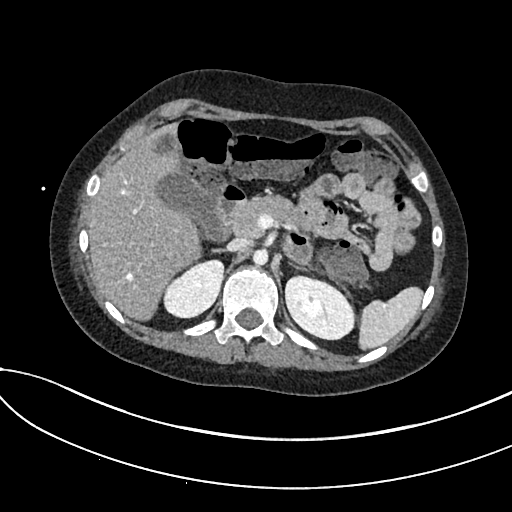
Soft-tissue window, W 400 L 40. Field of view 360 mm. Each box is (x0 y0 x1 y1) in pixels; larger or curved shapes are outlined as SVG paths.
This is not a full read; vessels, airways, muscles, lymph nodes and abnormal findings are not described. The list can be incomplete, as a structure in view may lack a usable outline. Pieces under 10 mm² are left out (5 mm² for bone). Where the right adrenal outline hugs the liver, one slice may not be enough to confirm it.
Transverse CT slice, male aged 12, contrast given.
Anatomy:
Liver at outline M176 121L175 133L164 131L150 141L149 151L152 154L167 156L175 152L180 159L178 170L164 171L156 179L153 193L162 204L195 224L202 254L167 283L152 317L147 321H136L110 302L98 284L88 235L90 204L104 174L115 162L141 139Z; 64.5 cm². Gallbladder: outline M166 133H171L174 136L177 142L176 148L173 151L165 154H157L153 152L151 150V144L153 139Z; outline M168 172H178L190 177L215 196L217 215L231 232L228 240L214 241L209 238L199 222L173 209L157 196L155 186L161 176Z; 15.0 cm². Right kidney: outline M212 259L221 261L224 267L219 290L212 304L201 313L191 317H178L170 313L164 305L165 291L170 283L197 264Z; 12.0 cm². Large intestine: outline M186 117L218 120L226 122L236 132L282 140L321 132L327 136V146L310 171L297 183L262 179L247 181L225 174L227 181L220 183L214 193L182 169L177 127Z; (197 224 208 241); outline M341 240L349 242L359 250L369 272L368 279L361 285H349L343 283L331 276L318 265L317 251Z; outline M352 138L361 140L365 149L383 152L396 160L399 165V170L396 175H379L374 183L368 187L365 179L356 169L343 172L337 170L331 161V154L338 144L344 140Z; 53.8 cm². Right adrenal gland at (210 248 227 252). Duodenum at outline M228 183L233 184L242 189L246 194V198L233 208L232 229L226 226L223 222L217 208L218 188L221 185Z; outline M287 231H297L304 234L309 239L313 252L307 264L299 265L285 255L283 251V239Z; 8.2 cm². The pancreas is at outline M266 195H276L289 200L293 204V221H280L268 213H262L255 221L257 226L264 232L261 237L252 239L235 236V208L244 201H257Z; 8.3 cm². The spinal canal is at outline M244 309H252L256 311L260 315L262 322L252 329H247L238 323L235 320V318L238 313Z. Left kidney: outline M294 276L322 280L345 296L354 316V324L348 334L340 339L329 340L317 337L297 324L285 301L286 283Z; 16.4 cm². The left adrenal gland is at outline M286 261H290L300 267L307 268L310 271H301Z. The small intestine is at outline M327 172L340 180L349 172L357 173L368 189L382 176L393 178L396 188L414 200L421 216V225L414 231L416 243L412 251L403 256L395 252L391 265L377 272L369 266L366 254L350 240L343 237L329 240L299 228L294 219L298 193Z with a hole M339 193L355 199L364 210L375 214L373 224L379 230L375 235L374 253L363 239L348 230L347 214L333 200Z; 34.9 cm². Spleen: outline M413 286L419 287L423 291V296L417 310L408 323L399 332L381 344L368 350L360 349L357 344L364 306L378 298L387 301L402 290Z; 12.2 cm². The bones are at (79 231 87 250); (87 176 99 195); (106 302 123 322); outline M209 321H213V327L199 335H190L185 332L190 328Z; outline M253 269L261 274L264 273L275 286L277 304L272 321L275 329L283 337L273 345L260 334L254 335L248 340L242 335L233 334L226 342L220 343L216 338L215 331L224 322L225 307L223 301L226 283L237 272Z with a hole M246 306L255 308L264 320L258 327L249 331L242 328L233 318Z; outline M287 329L299 334L308 340L314 345L315 348L306 347L296 343L286 331Z; (360 347 386 361); (412 172 427 191); (422 286 433 308); (432 226 441 245). The skin surface is at outline M203 69L233 70L279 82L362 88L393 102L416 126L451 188L467 240V284L459 321L447 344L422 368L392 383L337 397H305L253 387L193 385L168 379L118 359L95 343L76 323L60 296L50 260V222L60 183L82 147L127 106L172 76Z.